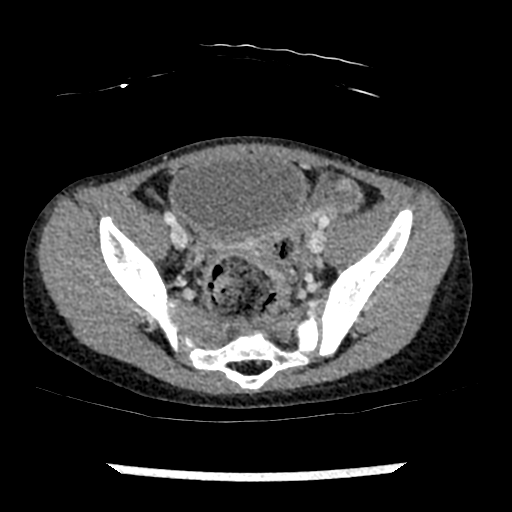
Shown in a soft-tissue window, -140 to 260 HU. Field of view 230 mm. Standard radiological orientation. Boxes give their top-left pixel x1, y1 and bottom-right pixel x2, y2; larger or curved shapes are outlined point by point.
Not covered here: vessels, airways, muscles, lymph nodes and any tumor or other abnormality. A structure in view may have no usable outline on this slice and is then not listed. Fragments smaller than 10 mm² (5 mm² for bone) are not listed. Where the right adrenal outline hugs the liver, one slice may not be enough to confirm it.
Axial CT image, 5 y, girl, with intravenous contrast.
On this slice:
The large intestine is at outline [299, 227, 304, 232, 304, 241, 300, 252, 290, 264, 285, 266, 277, 265, 260, 255, 259, 249, 262, 245, 285, 238]. Urinary bladder: outline [246, 154, 280, 158, 302, 172, 307, 183, 307, 196, 301, 211, 275, 231, 246, 240, 213, 239, 188, 226, 169, 202, 169, 190, 177, 172, 197, 162]. Rectum: outline [234, 251, 256, 256, 284, 275, 289, 286, 290, 303, 282, 317, 261, 327, 247, 328, 224, 323, 205, 310, 205, 270, 218, 254]. Uterus and cervix: x1=228 y1=240 x2=258 y2=248; x1=272 y1=225 x2=294 y2=239; x1=304 y1=209 x2=319 y2=222. Skeleton: outline [107, 216, 157, 270, 166, 291, 166, 302, 173, 305, 167, 307, 167, 314, 176, 328, 176, 349, 159, 322, 126, 293, 108, 269, 101, 251, 99, 231, 101, 219]; outline [310, 312, 316, 322, 318, 337, 316, 346, 312, 350, 300, 352, 307, 358, 307, 362, 278, 370, 255, 389, 242, 387, 228, 378, 221, 370, 197, 368, 190, 358, 190, 353, 196, 348, 217, 350, 240, 337, 253, 336, 257, 333, 281, 352, 293, 353, 299, 349, 298, 327, 311, 317] with a hole [250, 358, 269, 359, 272, 365, 257, 376, 243, 376, 224, 366, 227, 361]; outline [405, 209, 411, 212, 412, 220, 401, 255, 368, 296, 335, 350, 321, 355, 321, 319, 331, 287, 343, 271, 379, 243, 398, 214]. Outer skin contour: outline [230, 136, 284, 138, 324, 148, 423, 182, 452, 206, 467, 239, 472, 293, 461, 336, 440, 364, 407, 384, 376, 393, 282, 408, 213, 409, 139, 395, 93, 375, 57, 355, 40, 341, 28, 321, 24, 306, 23, 264, 30, 231, 44, 207, 64, 188, 83, 178, 125, 168, 194, 142].